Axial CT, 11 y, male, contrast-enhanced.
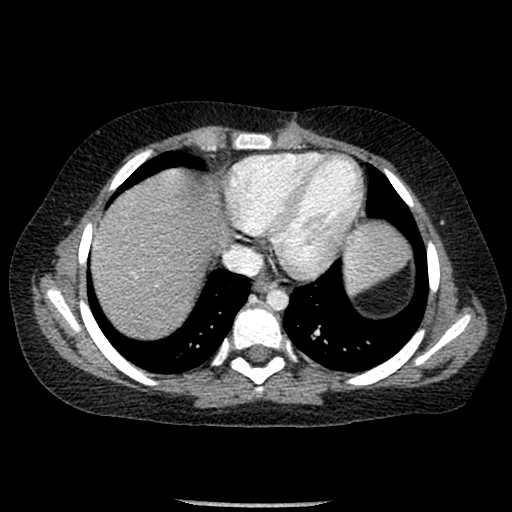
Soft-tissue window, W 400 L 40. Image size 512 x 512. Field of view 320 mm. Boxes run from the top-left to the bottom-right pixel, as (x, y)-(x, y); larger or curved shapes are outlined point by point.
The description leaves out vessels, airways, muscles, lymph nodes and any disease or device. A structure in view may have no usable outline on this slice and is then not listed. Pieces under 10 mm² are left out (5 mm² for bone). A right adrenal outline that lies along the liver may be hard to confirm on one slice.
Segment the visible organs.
Spinal canal at outline (257, 346) (266, 348) (268, 350) (268, 355) (263, 361) (256, 362) (249, 357) (249, 350). The right lung is at outline (215, 270) (244, 276) (249, 280) (249, 292) (214, 351) (200, 363) (181, 371) (148, 369) (128, 358) (102, 330) (90, 305) (91, 291) (103, 317) (118, 334) (132, 342) (158, 342) (173, 336) (185, 324) with a hole (189, 341) (198, 341) (200, 347) (197, 350) (188, 348); outline (165, 152) (180, 152) (182, 154) (190, 156) (195, 160) (193, 162) (177, 163) (174, 165) (170, 165) (168, 167) (164, 167) (149, 175) (146, 175) (142, 179) (128, 187) (122, 187) (122, 185) (143, 164); 26.0 cm². Left lung at outline (369, 166) (387, 179) (415, 223) (425, 252) (427, 296) (418, 325) (392, 355) (362, 369) (335, 369) (303, 351) (284, 327) (290, 297) (297, 288) (304, 287) (310, 291) (313, 287) (316, 290) (317, 280) (335, 266) (352, 310) (359, 317) (373, 322) (389, 320) (403, 312) (416, 293) (418, 269) (414, 245) (392, 221) (367, 211) (368, 192) (372, 185) with a hole (318, 323) (322, 325) (322, 335) (314, 341) (306, 340); 38.3 cm². The heart is at outline (317, 151) (338, 152) (357, 163) (363, 179) (363, 199) (334, 261) (318, 277) (303, 281) (289, 276) (261, 245) (232, 224) (224, 202) (223, 183) (232, 165) (243, 158); 52.2 cm². The esophagus is at outline (263, 277) (269, 280) (271, 283) (271, 288) (266, 293) (258, 294) (252, 288) (252, 284) (257, 279); 1.0 cm². Liver at outline (171, 169) (199, 170) (213, 181) (225, 214) (227, 236) (212, 258) (193, 304) (179, 325) (162, 337) (137, 339) (119, 330) (106, 315) (94, 284) (92, 250) (98, 227) (110, 205) (135, 184); outline (365, 220) (384, 222) (396, 230) (407, 243) (409, 256) (397, 269) (372, 285) (359, 291) (347, 291) (342, 273) (346, 245) (357, 225); 79.9 cm². The bones are at outline (50, 290) (55, 290) (59, 292) (64, 303) (77, 323) (78, 329) (76, 330) (70, 325) (50, 299) (48, 296) (48, 292); outline (89, 224) (92, 229) (91, 241) (89, 244) (87, 256) (83, 261) (80, 261) (78, 257) (80, 242) (82, 234); outline (82, 303) (87, 307) (97, 326) (118, 354) (133, 368) (154, 383) (143, 383) (131, 377) (114, 365) (102, 353) (86, 328) (80, 307); outline (145, 152) (148, 152) (149, 154) (144, 160) (121, 183) (113, 188) (111, 187) (112, 181) (119, 171) (130, 160); (214, 340)-(228, 364); outline (277, 357) (281, 358) (283, 361) (283, 366) (269, 375) (260, 383) (256, 383) (250, 377) (232, 367) (232, 362) (237, 358) (241, 358) (251, 368) (264, 368) (274, 358); outline (258, 309) (271, 314) (277, 322) (279, 334) (281, 337) (278, 346) (274, 347) (262, 343) (252, 343) (247, 346) (237, 347) (234, 339) (234, 329) (238, 316) (247, 310); outline (243, 134) (257, 134) (265, 136) (269, 139) (270, 143) (267, 147) (257, 147) (252, 149) (239, 147) (236, 145) (236, 141) (239, 136); (286, 343)-(294, 358); outline (419, 332) (422, 333) (422, 337) (417, 347) (413, 353) (396, 370) (372, 383) (362, 385) (350, 382) (353, 378) (370, 371) (392, 358); outline (386, 171) (390, 172) (405, 188) (411, 197) (411, 205) (407, 203) (395, 189) (388, 178); outline (466, 315) (469, 317) (469, 319) (462, 331) (438, 348) (424, 361) (419, 364) (416, 363) (416, 360) (420, 356) (428, 352) (454, 324); outline (430, 244) (432, 244) (435, 248) (439, 264) (439, 282) (435, 289) (430, 285) (428, 276) (427, 254) (428, 246). Skin surface: outline (184, 100) (229, 102) (275, 110) (302, 110) (328, 105) (360, 106) (402, 120) (439, 150) (463, 190) (495, 264) (505, 297) (501, 326) (489, 359) (461, 405) (444, 413) (399, 415) (325, 427) (173, 425) (88, 413) (60, 400) (42, 385) (24, 358) (14, 326) (8, 275) (16, 243) (65, 162) (90, 134) (108, 121) (139, 108).